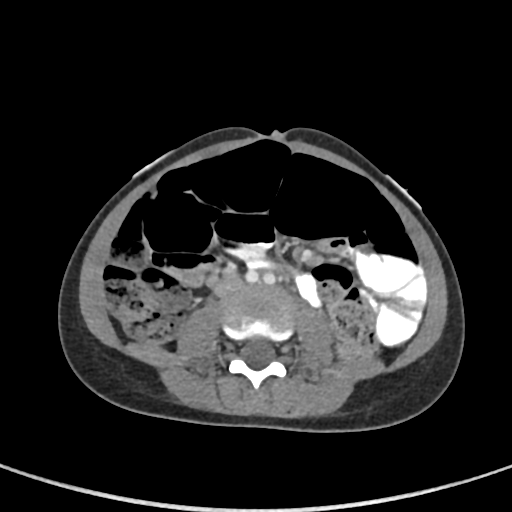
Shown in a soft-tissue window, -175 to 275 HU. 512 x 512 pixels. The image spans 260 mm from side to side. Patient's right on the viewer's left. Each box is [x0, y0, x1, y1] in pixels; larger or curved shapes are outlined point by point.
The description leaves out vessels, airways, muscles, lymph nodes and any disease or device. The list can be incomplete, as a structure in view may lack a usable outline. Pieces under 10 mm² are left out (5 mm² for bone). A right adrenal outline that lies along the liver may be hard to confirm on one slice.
CT, axial slice, female, 6 years old, contrast given.
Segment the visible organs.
Small bowel at outline 152,252 163,254 181,253 198,256 213,253 218,256 219,262 213,269 209,270 205,274 203,283 199,287 193,287 167,269 153,263 151,260; outline 223,213 266,215 277,234 275,243 267,251 268,256 276,262 307,272 315,284 320,307 313,307 301,297 295,280 287,272 280,269 249,268 240,258 219,248 214,242 214,235 217,222; outline 383,194 395,205 407,225 426,280 426,304 417,328 406,341 394,346 384,344 378,336 374,307 363,291 367,287 353,262 346,256 322,251 316,246 319,241 350,238 363,233 372,223; area 32.6 cm². Large bowel: outline 262,138 283,142 369,178 376,185 379,198 368,225 350,236 303,239 281,233 267,213 230,212 218,207 220,214 204,253 156,250 149,253 149,261 154,266 177,277 191,290 191,303 180,334 165,343 151,343 127,335 107,310 101,291 101,273 108,246 127,209 166,170 180,165 187,168 192,162; outline 323,262 346,265 355,284 369,302 374,316 375,334 380,344 380,350 374,358 366,361 348,361 336,356 336,337 330,325 328,312 318,295 318,286 310,273 313,266; area 76.6 cm². Bone: outline 256,321 266,323 275,332 288,331 289,334 283,339 274,339 267,335 258,333 241,338 235,338 230,336 226,332 227,328 233,330 240,330 243,326 251,324; outline 234,360 242,361 250,369 254,371 262,370 273,362 278,362 284,367 285,373 282,376 270,374 266,376 257,386 255,386 251,380 244,374 239,372 235,373 230,370 230,364. The body surface (skin) is at outline 224,128 240,128 265,138 299,128 324,132 356,150 400,185 419,205 453,264 464,318 463,348 456,371 443,393 428,408 395,425 364,431 303,432 206,425 154,417 119,407 93,392 72,370 60,341 58,301 66,267 83,233 102,207 145,166 198,136.